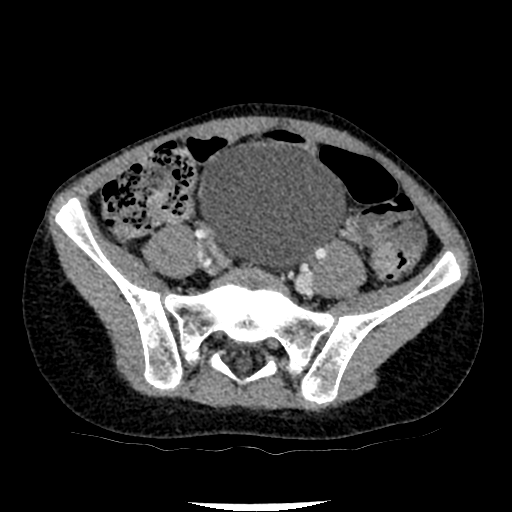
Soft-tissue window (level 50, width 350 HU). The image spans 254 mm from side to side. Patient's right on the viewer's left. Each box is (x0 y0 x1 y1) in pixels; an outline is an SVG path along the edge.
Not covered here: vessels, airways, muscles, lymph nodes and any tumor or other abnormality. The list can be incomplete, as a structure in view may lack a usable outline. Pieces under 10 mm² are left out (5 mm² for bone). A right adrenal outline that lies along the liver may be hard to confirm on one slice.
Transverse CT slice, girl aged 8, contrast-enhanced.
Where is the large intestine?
Outline M168 139L178 141L196 164L198 181L193 194L195 215L192 219H201L208 225L232 260L225 269L211 257L202 239L204 230L195 227L191 219L156 228L120 243L114 242L102 225L101 185Z; outline M324 143L375 157L397 178L399 182L398 192L393 197L380 203L367 205L355 203L347 195L337 174L318 158V149Z; (369 237 420 282).
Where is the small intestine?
Outline M273 127L290 128L305 135L315 144V153L313 154L301 147L270 139L241 138L216 152L201 166L180 139L187 134H252Z; outline M401 192L410 197L423 218L428 236L426 249L422 250L410 238L397 234L384 238L372 249L338 235L350 213L362 207L385 203Z.
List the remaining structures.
Urinary bladder: outline M260 141L292 146L311 154L334 173L345 195V214L337 233L304 258L286 265H260L228 251L200 206L199 183L207 163L226 148Z
Skeleton: outline M72 198L79 202L91 234L106 259L131 284L159 295L181 367L179 382L172 388L156 387L146 379L141 336L129 302L107 272L55 220L62 206Z; outline M226 285L251 291L279 292L299 308L329 314L333 322L318 337L307 362L299 371L290 368V355L277 338L268 336L243 341L222 329L212 330L205 336L195 350L197 357L188 360L182 348L178 320L166 307V297L170 294L197 296Z; (211 353 235 378); (246 360 275 381); outline M447 252H451L455 258L460 271L459 278L409 303L375 325L351 355L340 378L337 393L330 401L318 403L307 399L302 393V382L338 320L346 315L374 312L401 299L426 278Z
Outer skin contour: outline M244 103L296 104L341 116L424 178L458 219L471 245L479 273L483 326L477 353L465 378L433 412L408 423L338 440L247 436L144 439L111 433L84 421L59 400L43 378L24 327L22 286L30 245L55 191L81 169L123 146L204 112Z